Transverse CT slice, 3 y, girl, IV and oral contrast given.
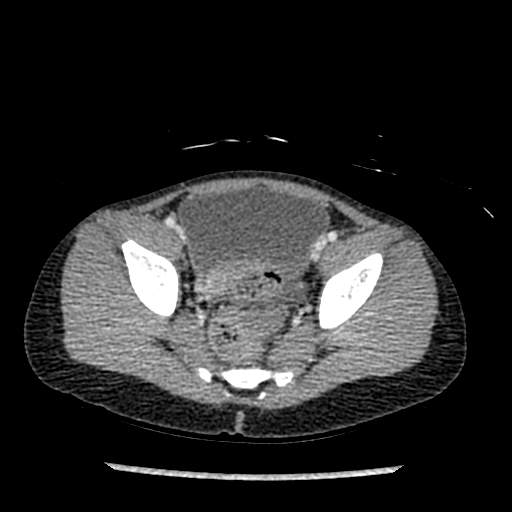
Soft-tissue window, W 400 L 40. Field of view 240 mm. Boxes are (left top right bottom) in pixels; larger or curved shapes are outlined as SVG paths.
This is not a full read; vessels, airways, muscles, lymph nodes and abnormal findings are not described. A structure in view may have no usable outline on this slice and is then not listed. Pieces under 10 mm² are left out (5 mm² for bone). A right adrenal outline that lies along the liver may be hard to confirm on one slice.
On this slice:
- Urinary bladder: outline M257 184L322 205L328 215L327 227L310 246L305 262L293 271L277 274L254 261L237 259L198 279L178 217L182 199L187 195H204Z; about 22.7 cm² on this slice
- Rectum: outline M218 306L236 307L267 328L270 335V344L265 357L260 362L251 366L234 367L223 364L217 358L208 343L207 327L211 314Z; about 6.7 cm² on this slice
- Large intestine: (228 271 278 309); about 3.1 cm² on this slice
- Skeleton: outline M128 240H132L143 248L161 256L173 266L177 275L178 291L176 305L169 315H161L152 311L138 297L132 287L122 249V244Z; (198 368 210 381); (222 369 269 388); (275 372 292 386); outline M375 253L381 256L382 263L371 293L345 321L335 327H323L319 319V306L322 292L327 282L336 274Z
- Outer skin contour: outline M231 170L285 172L317 180L401 220L418 233L449 275L463 311L465 357L453 381L430 399L400 411L334 431L283 438L208 435L159 427L92 405L43 382L34 372L26 354L24 321L37 278L62 238L85 217L108 204L205 174Z